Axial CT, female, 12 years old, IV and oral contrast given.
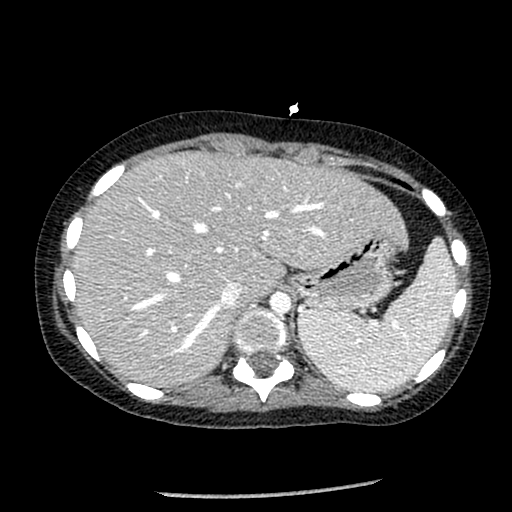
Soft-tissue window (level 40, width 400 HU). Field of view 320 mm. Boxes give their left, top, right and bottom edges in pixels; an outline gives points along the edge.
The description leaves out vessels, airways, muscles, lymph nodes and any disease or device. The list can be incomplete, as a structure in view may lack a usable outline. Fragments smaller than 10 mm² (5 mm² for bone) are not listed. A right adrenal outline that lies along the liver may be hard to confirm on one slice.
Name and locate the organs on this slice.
- Liver: outline (179, 151) (260, 155) (354, 174) (380, 191) (400, 212) (405, 223) (407, 247) (391, 233) (380, 230) (320, 267) (306, 269) (286, 263) (287, 271) (276, 287) (237, 314) (225, 352) (210, 372) (173, 387) (153, 387) (131, 381) (100, 356) (76, 312) (76, 249) (89, 213) (129, 169) (150, 158)
- Spinal canal: left=246, top=348, right=279, bottom=374
- Esophagus: left=288, top=273, right=307, bottom=288
- Spleen: outline (436, 235) (443, 239) (455, 273) (450, 320) (441, 344) (412, 378) (396, 389) (380, 393) (351, 393) (338, 388) (305, 353) (297, 329) (299, 313) (309, 309) (342, 309) (369, 322) (378, 322) (390, 304) (412, 283) (427, 247)
- Stomach: outline (381, 231) (389, 233) (401, 244) (392, 259) (394, 282) (387, 296) (375, 304) (361, 308) (311, 307) (302, 301) (299, 292) (308, 284) (308, 272) (323, 268)
- Skeleton: left=63, top=270, right=74, bottom=301; left=66, top=217, right=82, bottom=248; outline (78, 326) (83, 328) (88, 335) (98, 355) (98, 359) (91, 356) (81, 344) (78, 339) (76, 331); outline (122, 165) (124, 169) (117, 180) (105, 191) (98, 195) (94, 195) (93, 190) (101, 177) (111, 169); left=127, top=383, right=162, bottom=399; outline (240, 358) (243, 358) (253, 370) (253, 376) (255, 378) (265, 379) (271, 377) (280, 362) (285, 359) (293, 367) (293, 373) (288, 379) (278, 382) (270, 390) (265, 400) (262, 401) (259, 394) (249, 384) (238, 380) (234, 376) (233, 369) (237, 365); left=236, top=309, right=285, bottom=352; left=347, top=394, right=380, bottom=406; outline (440, 350) (444, 351) (444, 356) (437, 368) (426, 378) (421, 381) (416, 381) (415, 378) (417, 377) (423, 365) (435, 353); outline (423, 190) (430, 191) (440, 200) (445, 209) (445, 212) (442, 215) (438, 215) (426, 203) (422, 195); left=451, top=240, right=466, bottom=265; left=452, top=289, right=466, bottom=316
- Outer skin contour: outline (195, 110) (230, 110) (268, 116) (296, 114) (369, 128) (417, 152) (465, 198) (479, 223) (487, 247) (491, 277) (489, 300) (483, 325) (467, 362) (449, 389) (428, 409) (391, 425) (333, 423) (253, 429) (189, 427) (128, 413) (77, 383) (55, 363) (42, 337) (34, 288) (36, 246) (54, 198) (88, 158) (119, 135) (162, 116)